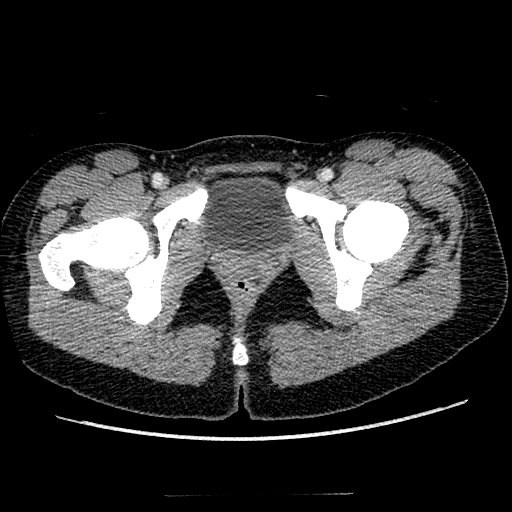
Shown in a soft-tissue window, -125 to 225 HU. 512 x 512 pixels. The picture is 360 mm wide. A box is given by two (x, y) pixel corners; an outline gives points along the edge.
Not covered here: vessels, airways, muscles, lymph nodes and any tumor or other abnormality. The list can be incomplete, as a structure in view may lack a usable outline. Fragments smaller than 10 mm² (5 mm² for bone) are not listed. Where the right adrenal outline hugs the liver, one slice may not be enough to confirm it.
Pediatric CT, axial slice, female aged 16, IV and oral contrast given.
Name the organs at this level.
Right proximal femur, urinary bladder, rectum and left proximal femur.
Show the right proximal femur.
Outline (118, 218) (133, 220) (145, 231) (147, 249) (137, 262) (125, 267) (106, 268) (71, 259) (68, 269) (74, 284) (69, 289) (62, 289) (49, 283) (39, 255) (50, 241) (62, 234) (76, 234) (106, 220).
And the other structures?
- Urinary bladder: outline (242, 181) (268, 182) (281, 190) (296, 231) (293, 245) (263, 255) (220, 251) (203, 245) (199, 227) (211, 192) (219, 185)
- Rectum: outline (241, 269) (255, 270) (258, 274) (259, 280) (257, 285) (251, 292) (246, 295) (237, 296) (232, 292) (229, 286) (229, 280) (234, 273)
- Left proximal femur: outline (369, 201) (392, 204) (401, 209) (408, 220) (408, 230) (399, 248) (391, 256) (378, 261) (368, 261) (358, 257) (349, 249) (344, 237) (344, 225) (347, 217) (356, 207)
- Other bones: outline (199, 188) (204, 190) (206, 196) (199, 217) (196, 221) (190, 221) (184, 217) (179, 219) (168, 240) (167, 263) (160, 288) (161, 309) (148, 322) (137, 323) (126, 309) (132, 291) (129, 280) (122, 270) (137, 263) (146, 254) (154, 258) (159, 254) (160, 243) (154, 222) (155, 216) (172, 202); outline (237, 343) (241, 344) (245, 349) (247, 360) (244, 363) (236, 363) (233, 360) (234, 349); outline (290, 187) (322, 196) (345, 207) (348, 215) (343, 221) (339, 220) (335, 224) (335, 246) (338, 250) (346, 247) (358, 258) (369, 262) (372, 268) (363, 284) (360, 303) (355, 308) (346, 310) (336, 304) (336, 277) (320, 225) (317, 219) (311, 215) (301, 217) (295, 215) (286, 195)
- Skin surface: outline (366, 132) (419, 134) (447, 145) (474, 171) (489, 202) (510, 275) (510, 292) (495, 324) (450, 360) (411, 385) (360, 407) (322, 417) (285, 421) (259, 421) (243, 411) (221, 421) (139, 415) (77, 395) (40, 377) (26, 365) (1, 295) (1, 218) (21, 186) (49, 160) (74, 148) (103, 142) (171, 150) (238, 134) (329, 142)